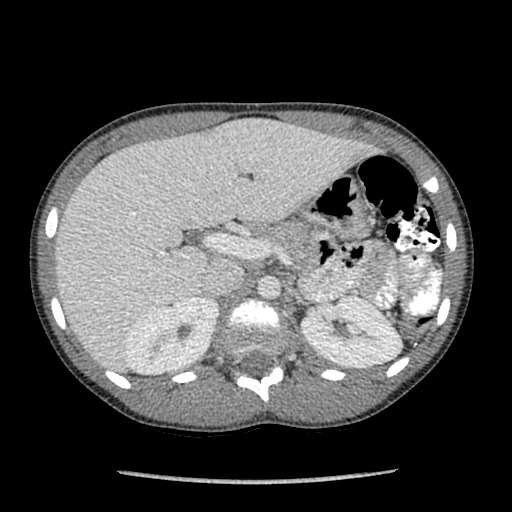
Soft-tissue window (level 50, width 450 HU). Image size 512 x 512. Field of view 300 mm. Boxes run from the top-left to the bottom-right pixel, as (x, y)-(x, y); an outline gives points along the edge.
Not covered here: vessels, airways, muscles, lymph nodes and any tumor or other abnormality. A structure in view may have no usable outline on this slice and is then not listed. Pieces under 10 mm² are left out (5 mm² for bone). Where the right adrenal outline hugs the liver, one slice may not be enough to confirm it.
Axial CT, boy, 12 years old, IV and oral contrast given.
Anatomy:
Spinal canal at outline (256, 350) (266, 353) (271, 359) (269, 370) (264, 375) (252, 375) (246, 372) (243, 368) (242, 361) (244, 357) (249, 352). Liver: outline (243, 117) (280, 120) (366, 142) (384, 151) (372, 153) (338, 174) (274, 223) (232, 220) (210, 228) (186, 230) (183, 238) (188, 245) (219, 252) (241, 263) (246, 270) (242, 283) (229, 292) (195, 295) (145, 310) (133, 320) (123, 336) (121, 351) (129, 373) (118, 374) (104, 368) (74, 335) (58, 288) (56, 237) (68, 198) (85, 174) (115, 150) (197, 132); about 135.3 cm² on this slice. Stomach at outline (343, 174) (349, 174) (353, 178) (362, 201) (375, 214) (372, 229) (363, 238) (341, 239) (330, 229) (305, 221) (298, 215) (302, 207) (324, 187); about 10.6 cm² on this slice. Pancreas: outline (284, 221) (297, 221) (307, 227) (308, 246) (305, 265) (303, 268) (295, 267) (286, 248) (274, 240) (273, 232) (275, 227) (279, 223); about 4.1 cm² on this slice. Small intestine: outline (312, 228) (327, 231) (341, 244) (378, 238) (398, 254) (428, 254) (442, 267) (437, 307) (424, 313) (412, 313) (404, 309) (397, 299) (390, 308) (383, 310) (354, 293) (341, 294) (322, 302) (307, 299) (299, 292) (296, 281) (308, 262); about 28.3 cm² on this slice. Large intestine: outline (376, 154) (398, 158) (422, 188) (440, 230) (440, 243) (434, 250) (402, 252) (394, 249) (388, 242) (382, 219) (365, 202) (354, 170) (362, 160); outline (401, 312) (415, 316) (422, 316) (431, 313) (435, 315) (433, 324) (429, 331) (415, 345) (409, 344) (404, 339) (398, 327) (397, 315); about 21.4 cm² on this slice. Right kidney at outline (202, 297) (216, 301) (218, 317) (209, 344) (198, 361) (183, 369) (154, 375) (138, 373) (127, 364) (125, 341) (140, 318) (156, 308); about 18.6 cm² on this slice. The left kidney is at outline (341, 296) (355, 296) (373, 305) (387, 318) (402, 342) (398, 355) (370, 367) (345, 369) (325, 361) (316, 353) (303, 334) (300, 322) (316, 306) (334, 304); about 18.5 cm² on this slice. Skeleton at (46, 210)-(57, 236); (52, 300)-(64, 327); (107, 372)-(129, 387); (174, 372)-(194, 382); outline (250, 301) (257, 303) (259, 302) (263, 306) (272, 308) (277, 314) (276, 323) (274, 325) (271, 325) (268, 323) (246, 323) (242, 321) (234, 322) (231, 318) (234, 309) (241, 304); outline (275, 368) (281, 370) (282, 376) (279, 381) (268, 387) (267, 399) (265, 400) (253, 390) (246, 387) (242, 387) (238, 384) (238, 379) (241, 376) (245, 376) (259, 381) (269, 375); (323, 370)-(343, 380); (387, 358)-(407, 375); (424, 178)-(437, 191); (438, 300)-(449, 323); (446, 225)-(455, 249). Outer skin contour at outline (182, 102) (327, 102) (366, 108) (408, 129) (436, 156) (452, 178) (467, 212) (473, 243) (473, 277) (467, 308) (455, 337) (436, 365) (383, 411) (357, 423) (324, 429) (258, 425) (225, 433) (198, 433) (152, 427) (127, 418) (101, 400) (69, 371) (57, 355) (38, 317) (30, 283) (30, 234) (42, 193) (67, 155) (98, 128) (136, 110).